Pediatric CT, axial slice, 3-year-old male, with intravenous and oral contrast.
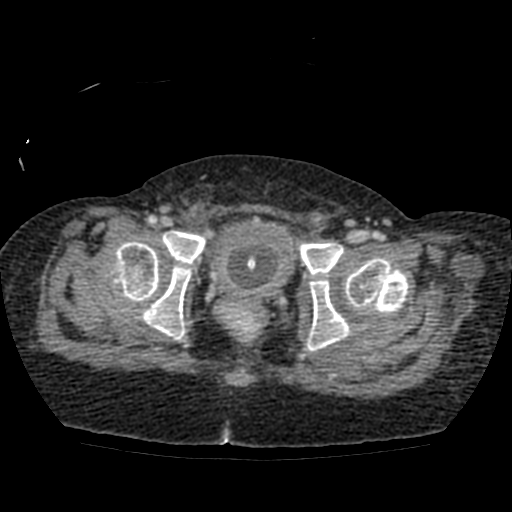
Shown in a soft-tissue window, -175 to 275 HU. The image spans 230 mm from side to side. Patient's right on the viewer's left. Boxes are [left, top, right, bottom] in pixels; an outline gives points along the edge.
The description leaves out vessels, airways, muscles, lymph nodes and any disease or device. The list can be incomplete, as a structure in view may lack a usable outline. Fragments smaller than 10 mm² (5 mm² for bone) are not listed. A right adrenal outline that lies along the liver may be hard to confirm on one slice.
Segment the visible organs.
| Label | Position |
|---|---|
| Urinary bladder | outline 246,220 274,222 286,227 293,240 294,260 286,283 264,293 242,296 230,291 218,279 214,256 220,231 233,222; 10.4 cm² |
| Rectum | outline 218,298 250,299 258,302 267,309 270,314 267,327 253,343 247,346 242,345 213,317 211,312 212,304; 4.1 cm² |
| Right femoral head | outline 128,242 142,242 147,244 154,251 158,261 158,284 152,293 141,300 135,300 127,296 123,291 123,287 111,278 111,272 117,261 117,249; 4.4 cm² |
| Left femoral head | outline 375,258 386,260 390,264 392,271 398,269 407,280 407,298 402,307 397,311 381,312 377,309 374,302 356,307 346,296 345,285 348,276; 5.2 cm² |
| Other bones | outline 175,267 186,270 188,269 190,271 189,279 183,293 182,338 179,341 174,340 172,337 156,329 143,318 144,312 149,310 168,289 173,269; outline 168,230 174,232 193,234 200,236 204,239 205,242 202,250 191,263 178,260 170,253 163,241 163,236; outline 329,242 340,244 343,249 342,253 334,265 328,271 324,273 318,271 312,274 302,259 300,252 301,245 311,243 321,244; outline 318,281 327,281 329,287 328,294 332,307 346,323 348,331 343,337 322,347 311,350 308,348 308,343 310,338 310,328 314,319 314,302 310,282 |
| Skin surface | outline 224,154 268,155 316,164 365,185 410,214 473,211 492,214 510,222 510,302 483,371 463,404 443,427 431,434 404,440 334,447 250,449 166,445 101,435 75,428 54,412 26,367 1,302 1,241 34,215 58,203 120,194 179,164 |